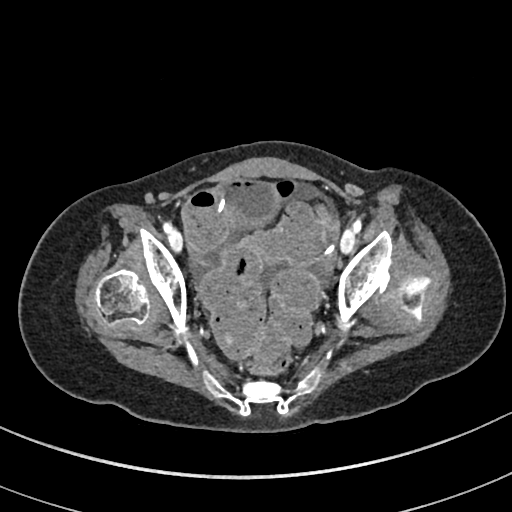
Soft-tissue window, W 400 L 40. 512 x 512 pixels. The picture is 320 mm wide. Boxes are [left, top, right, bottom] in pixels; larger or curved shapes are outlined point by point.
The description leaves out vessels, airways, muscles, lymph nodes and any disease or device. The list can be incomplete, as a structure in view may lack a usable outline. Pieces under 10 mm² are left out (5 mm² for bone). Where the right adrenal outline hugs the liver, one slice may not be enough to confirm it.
Pediatric CT, axial slice, 9-year-old girl, contrast given.
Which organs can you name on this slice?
Large intestine, urinary bladder, rectum, right femoral head and left femoral head.
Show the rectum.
Outline 286,354 290,358 290,363 282,373 276,375 256,375 251,373 245,366 245,363 247,361 251,361 264,366 269,366.
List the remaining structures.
Large intestine: outline 218,184 223,199 221,214 229,234 220,244 210,250 202,261 194,262 188,256 181,210 196,192 210,189; outline 302,201 326,206 335,217 338,228 336,264 329,282 320,292 317,307 311,313 311,339 305,345 288,349 270,364 250,358 232,360 218,345 210,328 210,316 198,300 200,279 220,266 220,254 227,247 253,232 271,230 288,204 with a hole 283,258 288,258 291,265 278,271 269,289 264,290 258,280 259,273; outline 281,180 292,180 294,183 293,192 286,198 280,195 276,185 276,182
Urinary bladder: outline 234,179 260,180 274,186 279,199 279,211 271,222 260,227 247,229 233,229 228,226 224,217 226,201 223,195 223,185
Right femoral head: outline 122,269 134,271 148,293 150,313 142,325 138,325 134,320 124,320 116,325 109,326 103,322 98,313 94,297 98,283 106,274
Left femoral head: outline 413,275 426,275 430,277 432,280 432,282 427,286 425,290 422,306 422,320 420,321 403,311 397,302 397,289 399,284 405,278
Other bones: outline 141,229 144,229 158,239 170,253 181,272 185,285 185,304 187,308 184,323 186,329 183,332 176,332 177,326 169,308 152,283 143,253; [187, 343, 197, 364]; outline 313,369 318,370 320,373 320,377 316,384 309,391 297,395 289,401 287,404 287,411 283,414 277,409 279,402 274,400 258,402 249,401 247,404 250,411 247,415 243,415 240,413 241,406 238,403 228,397 216,397 203,381 202,376 204,373 213,375 223,389 232,397 244,400 247,396 243,390 248,382 274,383 281,388 293,390 298,387 298,384 304,380; outline 383,231 387,232 391,241 390,263 387,269 388,282 382,292 378,287 344,322 341,320 338,304 340,276 351,260
Skin surface: outline 266,140 305,144 363,167 407,170 435,182 453,195 487,234 499,258 505,281 503,319 484,352 460,372 423,387 393,407 356,419 316,425 282,435 226,435 149,423 115,407 76,399 48,380 33,362 22,339 18,298 30,257 54,220 75,201 100,188 140,178 198,154